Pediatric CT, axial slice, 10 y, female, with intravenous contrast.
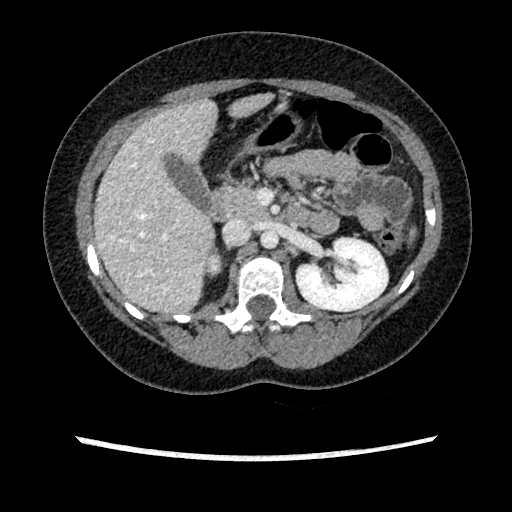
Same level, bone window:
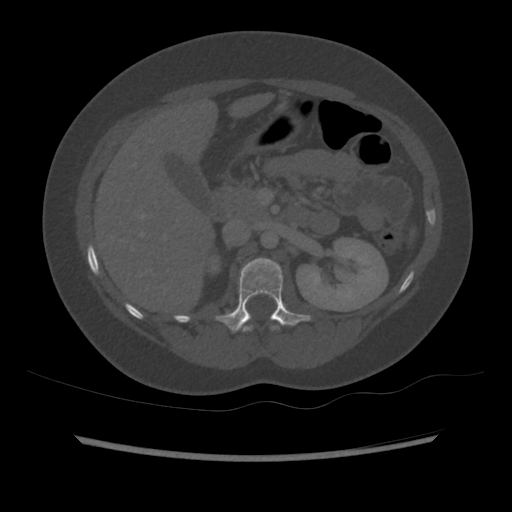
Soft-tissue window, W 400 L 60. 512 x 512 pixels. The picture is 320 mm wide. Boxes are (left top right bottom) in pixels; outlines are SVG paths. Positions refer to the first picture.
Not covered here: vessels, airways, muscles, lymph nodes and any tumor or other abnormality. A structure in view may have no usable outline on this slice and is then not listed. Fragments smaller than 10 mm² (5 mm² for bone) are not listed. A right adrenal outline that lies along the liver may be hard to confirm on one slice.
Outlined structures:
Liver at outline M201 97L216 104L217 117L199 157L194 158L172 148L163 150L159 157L174 189L210 220L214 239L203 264V283L193 307L183 313H164L134 304L109 277L94 236L95 200L104 172L133 131L160 112Z; outline M268 93L275 95L267 104L259 109L243 117H234L228 113L227 108L229 104L232 102L240 98Z. The gallbladder is at outline M169 149L184 154L192 159L197 165L213 198V210L210 216L193 206L170 181L161 160L162 154Z. The right kidney is at (205 251 222 279). The duodenum is at outline M218 172H223L229 175L238 181L240 184L238 187L231 190L227 196L226 205L230 216L224 222H217L214 221L212 218L215 208V201L212 192L220 185L214 178V175Z. Stomach at outline M282 110L293 112L301 117L303 120L301 132L294 139L280 147L256 153L245 159L232 170L231 174L223 171L221 168L226 156L276 113Z. Pancreas at (228 188 271 223). Spinal canal at (246 294 276 319). The small intestine is at outline M365 134H377L390 141L393 161L383 175L404 179L412 190L413 205L404 223H388L368 231L359 225L355 215L345 212L337 204L331 193L333 183L330 180L308 176L300 180L301 188H295L288 186L281 176L262 175V160L267 156L294 154L305 148L347 153L349 146Z; (282 202 341 233). Left kidney at outline M346 236L364 240L380 252L388 269L387 285L375 299L358 309L350 311L322 309L302 296L296 282V270L300 264L308 262L315 264L325 280L330 283H340L351 278L355 272L354 264L347 257L337 254L333 248L335 238Z. Large intestine: outline M319 97L339 100L370 112L383 121V129L380 132L369 131L356 136L340 151L330 150L318 141L315 124L300 114L296 107L300 100Z; (374 224 407 254). The spleen is at (407 221 419 250). Skeleton: (87 244 99 274); (125 303 143 319); (174 314 190 322); outline M260 257L272 260L279 265L282 275L281 300L285 307L295 314L309 315L310 319L301 320L294 325H280L279 329L272 330L270 326L278 322L270 319V316L277 305L275 300L265 293L253 295L246 302L245 306L251 317L244 325L251 326V329L243 331L240 328L232 331L222 321L215 318L231 312L237 307L240 270L249 261Z; (399 271 413 292); (426 209 435 224). Outer skin contour at outline M241 31L312 36L349 46L372 57L397 75L431 108L449 132L463 162L471 200V245L457 291L435 324L407 353L389 366L353 383L327 389L259 383L208 395L175 393L152 387L124 373L96 348L68 311L50 271L42 229L46 183L56 151L78 115L105 86L144 58L195 38Z.